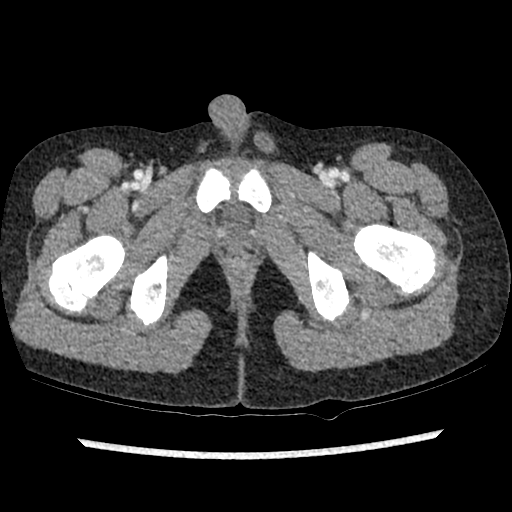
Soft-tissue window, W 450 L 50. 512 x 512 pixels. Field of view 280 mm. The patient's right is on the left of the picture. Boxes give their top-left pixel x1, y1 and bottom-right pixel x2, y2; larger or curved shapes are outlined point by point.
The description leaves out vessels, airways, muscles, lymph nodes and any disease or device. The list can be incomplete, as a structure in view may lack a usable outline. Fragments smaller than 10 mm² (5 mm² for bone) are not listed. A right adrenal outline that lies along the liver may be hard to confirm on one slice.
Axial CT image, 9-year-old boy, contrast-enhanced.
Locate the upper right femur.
Outline [99, 236, 110, 236, 119, 242, 124, 250, 123, 261, 113, 276, 95, 294, 86, 299, 86, 304, 81, 310, 68, 309, 58, 303, 49, 286, 54, 262].
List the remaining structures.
- Bladder: outline [227, 201, 240, 201, 244, 202, 248, 206, 251, 216, 247, 224, 231, 224, 222, 222, 222, 208]
- Prostate gland: outline [231, 229, 239, 229, 247, 233, 249, 238, 247, 249, 237, 251, 227, 249, 223, 246, 222, 241, 225, 235]
- Rectum: outline [229, 253, 244, 253, 249, 256, 249, 268, 244, 275, 236, 277, 230, 272, 227, 266, 227, 255]
- Gonad: outline [257, 131, 266, 132, 274, 140, 275, 150, 273, 153, 266, 154, 255, 145, 253, 137]
- Upper left femur: outline [369, 225, 386, 226, 426, 241, 435, 259, 435, 270, 429, 281, 416, 291, 406, 293, 397, 283, 364, 262, 357, 254, 353, 242, 356, 234]
- Remaining bones: outline [162, 256, 165, 257, 168, 266, 164, 308, 161, 315, 154, 322, 146, 325, 130, 307, 132, 287, 136, 277, 148, 269]; outline [211, 168, 219, 171, 228, 180, 230, 184, 230, 196, 228, 199, 223, 199, 219, 201, 208, 212, 204, 212, 199, 208, 196, 196, 199, 186, 206, 172]; outline [252, 169, 255, 169, 259, 173, 269, 190, 271, 202, 269, 208, 265, 212, 257, 210, 249, 202, 241, 200, 238, 197, 238, 186, 243, 177]; outline [310, 252, 314, 253, 329, 266, 339, 270, 342, 274, 349, 301, 345, 309, 332, 320, 329, 320, 320, 314, 313, 301, 307, 268, 307, 258]
- Body surface (skin): outline [222, 96, 234, 97, 253, 110, 298, 126, 396, 127, 420, 132, 447, 146, 481, 186, 510, 247, 510, 299, 490, 347, 465, 367, 419, 387, 365, 401, 326, 401, 276, 411, 240, 407, 197, 409, 129, 401, 65, 385, 31, 370, 18, 349, 1, 299, 1, 213, 22, 159, 44, 140, 73, 130, 126, 125, 167, 131, 189, 126, 201, 120, 211, 104]